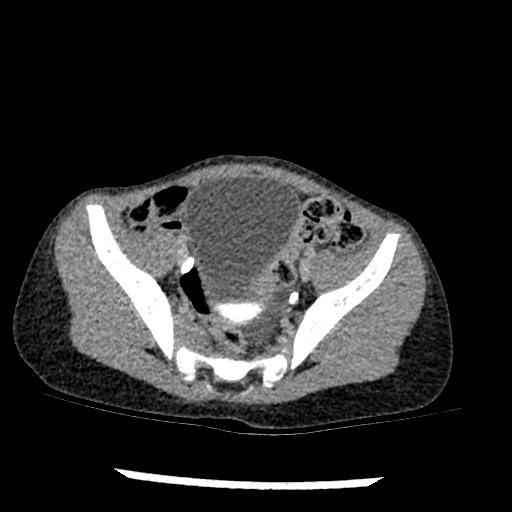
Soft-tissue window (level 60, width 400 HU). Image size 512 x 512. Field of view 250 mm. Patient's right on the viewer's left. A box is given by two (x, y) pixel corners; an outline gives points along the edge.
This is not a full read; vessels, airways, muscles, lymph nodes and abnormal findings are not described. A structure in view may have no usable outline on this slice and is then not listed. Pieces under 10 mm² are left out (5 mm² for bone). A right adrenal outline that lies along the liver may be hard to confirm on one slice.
Axial CT image, male aged 4, with intravenous contrast.
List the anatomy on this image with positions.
| Label | Position |
|---|---|
| Small intestine | outline (172, 184) (183, 184) (189, 189) (185, 202) (183, 232) (143, 235) (133, 233) (127, 222) (128, 209) (149, 194); about 5.8 cm² on this slice |
| Large intestine | outline (194, 265) (196, 265) (199, 269) (207, 289) (212, 306) (212, 311) (210, 313) (197, 313) (178, 286) (177, 282) (179, 276) (185, 274); outline (320, 196) (336, 198) (350, 211) (365, 230) (363, 244) (358, 250) (348, 254) (337, 254) (329, 247) (316, 251) (313, 246) (309, 246) (298, 258) (294, 284) (286, 285) (272, 293) (256, 292) (248, 281) (261, 274) (271, 258) (287, 245) (304, 202); about 13.8 cm² on this slice |
| Urinary bladder | outline (254, 176) (286, 184) (299, 200) (299, 211) (286, 242) (269, 257) (260, 272) (246, 282) (260, 295) (275, 294) (286, 287) (291, 289) (274, 332) (266, 336) (246, 336) (220, 319) (192, 250) (186, 225) (188, 200) (199, 182) (218, 177); about 30.2 cm² on this slice |
| Rectum | outline (210, 315) (216, 316) (225, 326) (237, 330) (244, 336) (246, 340) (245, 354) (237, 356) (229, 355) (222, 350) (209, 330) (200, 321) (201, 316); about 2.4 cm² on this slice |
| Skeleton | outline (90, 204) (102, 207) (108, 227) (120, 251) (131, 264) (150, 275) (164, 294) (169, 304) (173, 324) (174, 342) (171, 358) (165, 354) (129, 296) (95, 252) (86, 208); outline (181, 347) (206, 358) (227, 358) (244, 362) (254, 362) (257, 360) (272, 358) (279, 354) (285, 358) (287, 365) (281, 376) (272, 381) (271, 385) (268, 387) (264, 384) (265, 368) (262, 365) (252, 367) (239, 379) (229, 380) (220, 377) (215, 373) (214, 368) (211, 365) (198, 359) (194, 364) (193, 378) (188, 380) (185, 379) (187, 374) (179, 369) (176, 359) (176, 353); outline (389, 233) (399, 234) (399, 237) (390, 267) (384, 278) (376, 288) (344, 314) (313, 349) (292, 368) (294, 339) (307, 310) (322, 294) (343, 287) (355, 279) (366, 268) |
| Outer skin contour | outline (220, 154) (261, 155) (293, 162) (396, 214) (414, 229) (441, 282) (452, 335) (450, 371) (443, 388) (430, 403) (412, 411) (379, 417) (295, 429) (259, 429) (231, 421) (170, 417) (88, 401) (52, 388) (33, 371) (16, 343) (14, 310) (36, 247) (57, 214) (70, 201) (89, 190) (160, 180) (197, 160) |